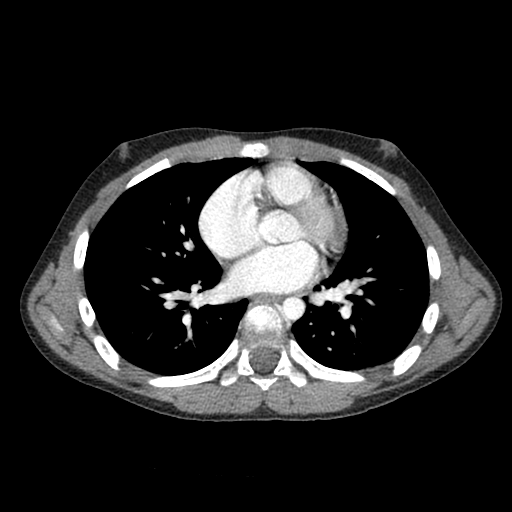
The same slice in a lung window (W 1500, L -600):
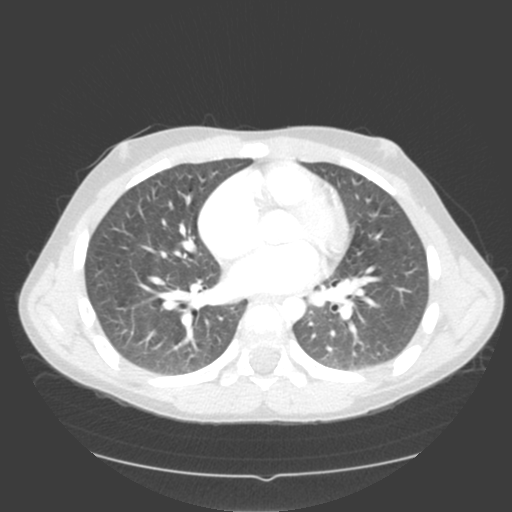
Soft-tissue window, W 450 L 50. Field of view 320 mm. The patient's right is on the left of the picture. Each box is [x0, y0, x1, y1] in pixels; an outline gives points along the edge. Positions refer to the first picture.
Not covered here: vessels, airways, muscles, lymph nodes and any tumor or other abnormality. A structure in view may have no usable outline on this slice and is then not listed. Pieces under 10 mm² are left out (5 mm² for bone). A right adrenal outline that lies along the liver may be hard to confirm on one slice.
Axial CT image, male, 11 years old, with intravenous and oral contrast.
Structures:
Right lung at outline 225,158 248,158 251,163 224,179 207,196 197,215 199,238 219,265 216,283 204,288 198,279 186,291 177,287 155,295 162,300 161,306 165,310 180,313 185,336 173,347 175,350 189,342 196,347 192,313 204,306 225,306 244,300 245,308 235,332 220,355 196,369 184,373 163,373 137,365 111,343 88,297 84,264 90,238 114,203 137,184 179,164 201,164 with a hole 181,223 186,234 193,237 194,252 184,250 181,245 184,238 179,233 with a hole 152,275 165,283 162,286 155,284 149,279; 82.7 cm². Heart: outline 277,161 291,162 331,188 345,217 345,243 332,270 311,289 289,294 266,290 243,294 230,284 222,264 202,237 199,217 214,191 231,176 247,168; 59.0 cm². The spinal canal is at [251, 348, 277, 373]. Esophagus: [252, 292, 280, 304]; 1.2 cm². Left lung: outline 312,162 342,166 384,190 403,210 425,251 427,302 423,314 406,345 385,361 346,368 333,363 324,364 302,348 292,330 307,312 312,313 312,307 335,304 339,317 347,321 355,307 354,297 358,296 370,306 377,304 364,294 363,289 377,277 346,277 336,283 331,279 348,248 351,228 336,189 305,166 with a hole 349,321 356,327 356,339 348,329; 58.9 cm². The bones are at [73, 231, 88, 268]; [79, 298, 94, 326]; outline 96,336 101,336 104,338 117,354 117,369 114,369 110,366 98,352 94,343 94,338; outline 165,158 168,160 169,166 154,172 133,185 128,187 127,186 133,177; outline 234,340 237,340 237,353 233,358 222,366 218,370 216,375 211,379 195,384 175,387 159,387 149,382 150,380 156,378 166,376 179,376 200,370 219,358 228,349; [221, 376, 236, 385]; [237, 349, 253, 375]; [241, 143, 267, 156]; [246, 305, 281, 331]; [251, 378, 276, 390]; outline 283,350 285,351 291,364 290,370 293,373 300,374 305,379 306,382 302,386 298,386 293,383 287,375 277,375 274,373 274,370 278,365; outline 291,340 294,341 307,356 317,363 327,368 356,373 363,379 360,381 353,382 340,382 314,377 290,354; outline 342,159 351,160 375,172 383,178 394,189 395,192 389,192 362,173 343,163 341,161; outline 413,346 418,346 420,348 418,356 405,371 395,375 394,362 407,349; [422, 303, 438, 333]; [427, 246, 440, 278]. The skin surface is at outline 192,127 236,132 331,128 393,144 428,182 456,227 495,278 501,293 501,309 489,336 460,366 416,391 362,413 312,421 198,421 172,417 82,383 58,369 28,335 22,321 20,302 26,281 66,208 90,174 124,142 166,130.